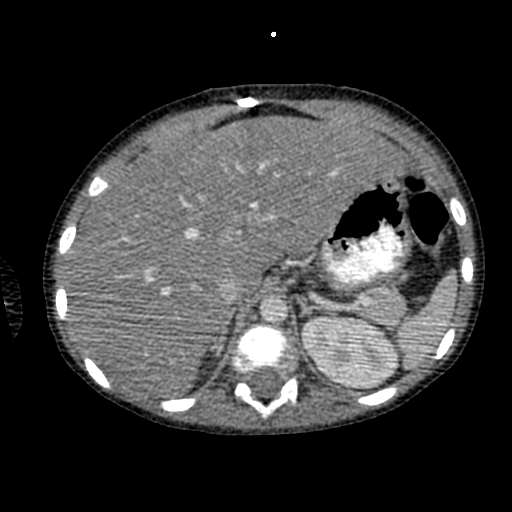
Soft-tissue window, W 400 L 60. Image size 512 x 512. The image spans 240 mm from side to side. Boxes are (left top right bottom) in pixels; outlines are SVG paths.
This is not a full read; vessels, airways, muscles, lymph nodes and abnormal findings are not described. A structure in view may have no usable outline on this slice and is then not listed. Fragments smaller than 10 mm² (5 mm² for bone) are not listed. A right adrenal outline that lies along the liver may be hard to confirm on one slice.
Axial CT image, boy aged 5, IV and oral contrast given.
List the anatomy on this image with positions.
- Vertebral canal: outline M260 370H272L277 374L280 380L279 388L268 397H262L257 395L253 391L250 384L252 376Z
- Liver: outline M276 115L320 118L377 134L404 149L413 159L418 173L367 182L346 201L313 247L269 264L249 292L226 306L204 348L195 381L183 393L175 397L154 395L114 377L98 365L81 344L72 325L67 301L65 274L68 256L92 204L126 166L160 144L227 122Z; area 116.5 cm²
- Spleen: outline M448 268H454L457 275L456 301L449 327L440 342L414 368L404 369V359L396 340V331L429 301L434 288Z; area 6.8 cm²
- Stomach: outline M378 180L394 183L403 194L412 239L411 252L404 265L384 281L354 289H338L322 277L316 264L318 254L350 200Z; area 16.5 cm²
- Pancreas: outline M379 286H389L397 290L405 299V314L402 319L394 325L385 326L375 323L361 317L356 310V301L361 294L366 290Z; area 3.5 cm²
- Large bowel: outline M407 177L424 180L439 195L447 208L452 225V246L449 261L444 268L433 264L416 242L408 212L404 184V179Z; area 6.5 cm²
- Right adrenal: outline M234 313L229 321V328L225 346L220 355L218 356L217 352L223 340V336L222 335L219 338L217 345L213 351L211 350L212 345L226 320Z
- Left adrenal: (298 298 314 318)
- Left kidney: outline M315 317L358 318L381 330L397 354V369L393 375L382 384L369 388L346 387L329 379L318 369L302 341L304 324Z; area 11.7 cm²
- Bone: (55 289 67 318); (59 226 75 253); (85 358 109 387); (89 177 107 195); (162 398 194 411); outline M291 379L295 380L297 387L295 401L293 402L288 398L286 401L277 406L265 416L254 406L244 400L241 396L235 393L238 384L244 383L250 390L249 395L251 398L259 402L264 407H267L280 397L283 386Z; outline M258 326L269 327L277 330L285 339L283 349L280 351L281 355L277 358L274 363L276 364L275 365L264 364L253 366L246 355L238 351L240 339L249 330Z; (358 388 395 405); (435 329 454 358); (450 199 465 225); (461 258 472 282)
- Body surface (skin): (1 265 19 311); outline M270 83L333 84L372 92L412 113L439 138L461 171L479 217L485 273L477 319L460 355L442 375L400 406L365 421L319 431L278 435H221L161 425L99 394L74 372L60 353L48 323L42 294V268L48 235L65 196L80 173L126 126L164 104L202 90Z